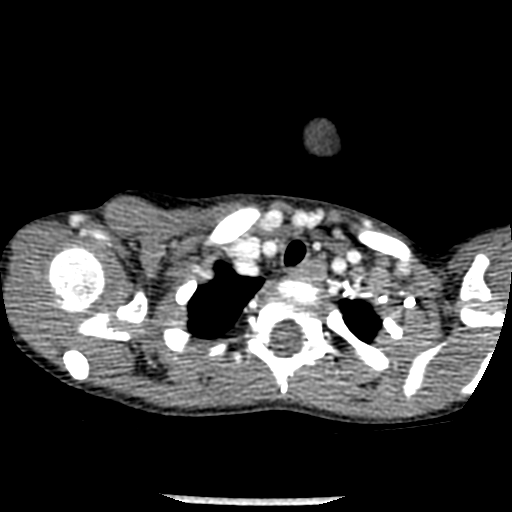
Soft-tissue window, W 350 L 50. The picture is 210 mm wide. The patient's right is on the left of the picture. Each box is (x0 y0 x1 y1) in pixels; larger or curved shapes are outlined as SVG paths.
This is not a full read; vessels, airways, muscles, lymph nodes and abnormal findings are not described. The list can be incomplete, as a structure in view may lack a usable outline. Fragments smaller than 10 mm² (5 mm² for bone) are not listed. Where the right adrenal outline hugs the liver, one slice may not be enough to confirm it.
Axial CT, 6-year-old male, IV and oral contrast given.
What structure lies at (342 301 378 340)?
Left lung.
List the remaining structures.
Vertebral canal: (271 321 302 353)
Right lung: outline M218 262L225 263L242 276L261 279V285L229 329L217 337L202 338L194 335L188 327V304L198 287L213 278L214 267Z
Esophagus: (294 260 325 282)
Bone: outline M72 248H80L90 253L101 266L103 276L101 292L87 307L79 311L67 310L61 306L62 304L58 300L62 302L64 299L56 293L49 280L50 266L54 258L63 251Z; (63 350 88 379); outline M100 313L108 315V320L106 322L107 328H112L114 332H126L129 335V338L126 340H122L99 337L94 335H86L79 330L81 324Z; (116 292 146 323); (164 328 188 351); (175 280 196 304); outline M247 208L255 209L259 213V216L247 230L233 241L224 243H217L211 241L210 237L212 233L217 225L223 219L240 209Z; (210 344 224 355); outline M271 302L290 304L293 306L294 312L308 313L311 318L319 320L323 339L334 350L332 352L327 351L321 357L315 359L312 364H302L293 371L292 375H288L286 377L287 389L284 393L281 391V387L270 367L248 349V342L258 333L253 329L249 319L252 317L256 321L260 310Z with a hole M288 316L293 317L302 326L307 340L303 343L302 349L291 358H277L264 345L268 341L267 335L270 327L279 319Z; (278 281 317 303); outline M335 309L339 312L341 319L347 329L358 340L378 349L384 355L388 360L387 367L381 370H376L368 365L361 358L356 349L343 336L329 327L327 323V317Z; outline M365 231L382 233L402 242L409 251V257L407 261H403L400 258L391 254L381 252L362 242L359 236L362 232Z; (383 317 402 339); outline M440 345H442L425 365L419 386L409 396L406 395L404 386L410 373V369L414 363V360L423 352Z; outline M479 254L484 255L488 260V264L483 271L482 279L489 290L491 298L485 301L477 297H471L467 300H463L460 296L464 278Z; (461 307 503 327); outline M489 353L490 357L480 377L476 381L472 391H462L463 388L475 377L481 367L482 362L488 356Z
Body surface (skin): outline M135 189L192 196L255 192L323 200L375 217L429 248L445 247L489 228L510 229L511 282L507 300L510 307L483 373L468 397L450 413L434 419L391 425L345 424L286 412L197 418L159 416L95 397L60 381L32 361L14 337L1 306L4 302L1 245L23 226L42 216L93 206Z